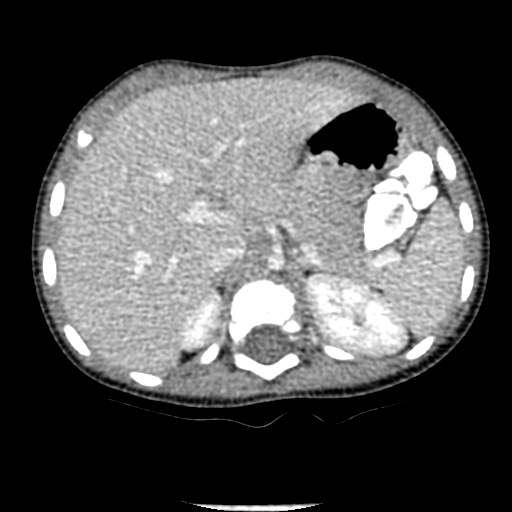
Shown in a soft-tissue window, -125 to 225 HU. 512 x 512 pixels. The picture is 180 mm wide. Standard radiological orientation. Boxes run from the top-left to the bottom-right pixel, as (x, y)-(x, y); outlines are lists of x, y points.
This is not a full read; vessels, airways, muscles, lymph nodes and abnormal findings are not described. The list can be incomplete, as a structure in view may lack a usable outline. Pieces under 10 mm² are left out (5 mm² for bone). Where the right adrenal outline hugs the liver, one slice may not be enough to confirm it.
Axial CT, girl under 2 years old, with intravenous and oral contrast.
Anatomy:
| Structure | Location |
|---|---|
| Spinal canal | (245, 329)-(289, 362) |
| Liver | outline (240, 79) (324, 84) (347, 89) (357, 95) (315, 121) (298, 137) (281, 191) (257, 225) (243, 259) (216, 279) (182, 313) (172, 364) (161, 371) (151, 372) (109, 359) (90, 345) (65, 314) (61, 301) (59, 237) (74, 169) (106, 123) (134, 98) (175, 85) |
| Spleen | outline (442, 197) (449, 201) (457, 219) (463, 247) (462, 272) (447, 313) (429, 332) (417, 336) (383, 292) (379, 277) (384, 269) (405, 257) (417, 230) |
| Stomach | outline (364, 101) (383, 105) (400, 127) (400, 145) (387, 165) (373, 175) (309, 165) (302, 153) (311, 134) (340, 111) |
| Pancreas | outline (295, 188) (301, 189) (313, 200) (334, 228) (352, 247) (382, 260) (381, 270) (376, 277) (361, 277) (336, 265) (313, 244) (298, 225) (281, 211) (280, 200) (282, 196) |
| Large intestine | outline (416, 149) (427, 153) (433, 163) (437, 179) (435, 197) (418, 211) (413, 223) (401, 236) (385, 247) (370, 250) (363, 239) (364, 216) (369, 194) (378, 181) |
| Right kidney | (181, 294)-(222, 350) |
| Left kidney | outline (317, 273) (355, 280) (389, 301) (406, 329) (407, 341) (403, 348) (391, 355) (374, 358) (355, 355) (329, 342) (316, 326) (306, 303) (306, 281) |
| Bones | (43, 249)-(56, 284); (50, 182)-(64, 215); (64, 325)-(89, 355); (78, 131)-(91, 146); (131, 372)-(160, 386); (201, 344)-(218, 363); outline (258, 280) (267, 280) (276, 286) (282, 285) (293, 295) (293, 311) (283, 323) (285, 325) (292, 320) (299, 328) (295, 331) (287, 331) (279, 324) (261, 323) (254, 325) (242, 338) (236, 340) (232, 337) (229, 329) (232, 321) (231, 306) (234, 296) (244, 285); (236, 354)-(298, 379); (325, 346)-(352, 359); (407, 336)-(432, 359); (437, 147)-(455, 179); (459, 202)-(472, 231); (461, 266)-(474, 300) |
| Skin surface | outline (310, 55) (348, 58) (404, 84) (436, 112) (464, 153) (479, 188) (490, 243) (483, 298) (464, 336) (446, 356) (421, 374) (382, 391) (350, 398) (197, 409) (140, 399) (88, 377) (69, 360) (55, 341) (38, 302) (31, 264) (32, 223) (40, 184) (50, 158) (74, 116) (113, 79) (153, 60) (259, 64) |